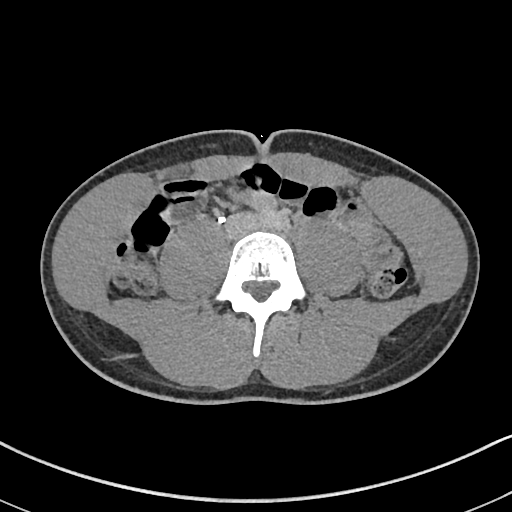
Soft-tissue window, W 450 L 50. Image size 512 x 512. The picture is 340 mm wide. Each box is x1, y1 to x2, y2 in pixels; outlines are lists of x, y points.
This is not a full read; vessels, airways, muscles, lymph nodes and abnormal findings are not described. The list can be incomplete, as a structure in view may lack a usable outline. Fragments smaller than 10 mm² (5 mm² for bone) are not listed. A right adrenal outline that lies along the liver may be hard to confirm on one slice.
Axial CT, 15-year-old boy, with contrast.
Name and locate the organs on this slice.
Small intestine: x1=159 y1=178 x2=209 y2=225; outline [255, 160, 268, 162, 284, 176, 328, 185, 346, 198, 360, 197, 400, 250, 402, 258, 368, 274, 352, 240, 333, 221, 309, 217, 299, 223, 295, 219, 296, 211, 280, 199, 277, 200, 278, 208, 270, 212, 257, 212, 232, 201, 226, 193, 230, 176]
Large intestine: outline [157, 193, 162, 194, 168, 201, 170, 234, 156, 254, 156, 292, 152, 295, 138, 295, 129, 287, 122, 289, 113, 282, 114, 250, 126, 238, 134, 219]; x1=368 y1=264 x2=408 y2=299
Bones: outline [258, 231, 273, 233, 288, 244, 304, 295, 293, 299, 287, 310, 277, 310, 268, 316, 260, 351, 255, 356, 254, 319, 247, 312, 235, 311, 228, 299, 217, 299, 217, 296, 226, 278, 234, 246, 243, 237] with a hole [253, 279, 277, 280, 280, 286, 265, 301, 257, 302, 241, 288, 244, 281]
Skin surface: outline [288, 129, 331, 134, 390, 156, 430, 180, 464, 213, 477, 242, 479, 275, 467, 317, 447, 350, 422, 374, 395, 389, 322, 405, 273, 401, 216, 405, 177, 403, 119, 387, 87, 367, 56, 328, 40, 278, 44, 237, 62, 203, 107, 165, 164, 140, 207, 130, 241, 130, 264, 137]